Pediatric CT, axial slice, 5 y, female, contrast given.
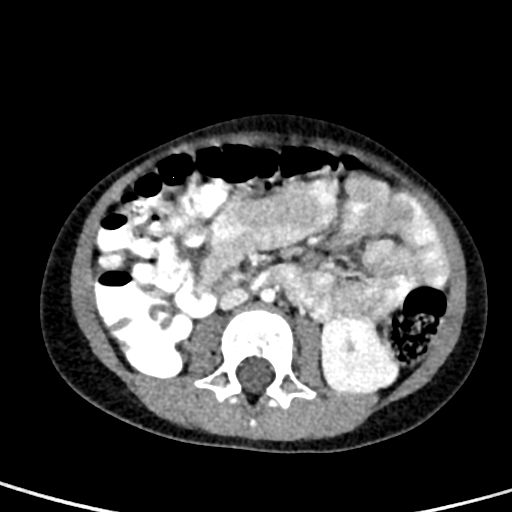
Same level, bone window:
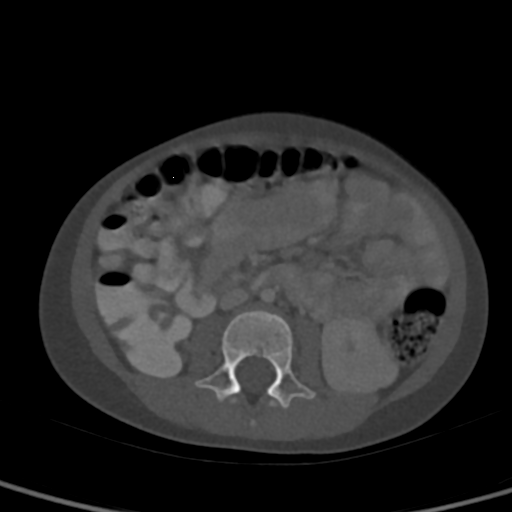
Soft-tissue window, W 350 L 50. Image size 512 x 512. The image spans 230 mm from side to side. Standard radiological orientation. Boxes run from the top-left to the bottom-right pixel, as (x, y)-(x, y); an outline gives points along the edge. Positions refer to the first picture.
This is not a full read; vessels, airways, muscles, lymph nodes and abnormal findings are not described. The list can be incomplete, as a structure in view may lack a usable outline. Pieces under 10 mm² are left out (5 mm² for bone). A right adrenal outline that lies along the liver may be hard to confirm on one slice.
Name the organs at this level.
Large intestine, small intestine and left kidney.
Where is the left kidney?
Outline (336, 317) (357, 318) (368, 322) (374, 328) (386, 352) (398, 368) (396, 378) (389, 386) (369, 393) (345, 393) (327, 383) (321, 362) (322, 332) (323, 325).
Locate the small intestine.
Outline (363, 171) (416, 197) (441, 237) (450, 268) (443, 286) (419, 282) (407, 288) (377, 327) (354, 315) (333, 315) (319, 322) (304, 308) (293, 305) (277, 285) (256, 292) (248, 291) (247, 283) (253, 276) (284, 262) (299, 262) (350, 279) (366, 274) (366, 266) (352, 251) (314, 233) (282, 247) (247, 254) (239, 263) (246, 273) (244, 282) (223, 293) (215, 309) (203, 317) (186, 313) (156, 284) (155, 268) (164, 231) (192, 180) (203, 178) (249, 196) (262, 197) (285, 182) (325, 177) (336, 177) (344, 182) (351, 174).
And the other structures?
- Large intestine: outline (226, 142) (332, 148) (357, 155) (364, 167) (347, 174) (289, 179) (265, 194) (248, 193) (203, 176) (192, 178) (164, 226) (157, 247) (153, 281) (158, 290) (190, 319) (193, 329) (175, 345) (183, 362) (176, 375) (162, 378) (143, 373) (128, 362) (98, 311) (94, 281) (98, 224) (115, 198) (160, 157) (187, 147); outline (421, 284) (436, 286) (445, 292) (448, 300) (447, 312) (425, 355) (415, 365) (404, 366) (396, 362) (387, 350) (382, 337) (382, 326) (402, 296)
- Bones: outline (253, 310) (276, 314) (289, 326) (292, 339) (290, 369) (297, 381) (315, 393) (312, 398) (295, 396) (286, 408) (277, 401) (274, 406) (269, 405) (273, 398) (266, 390) (276, 378) (276, 372) (270, 361) (260, 354) (246, 356) (235, 367) (235, 376) (240, 385) (236, 394) (239, 400) (236, 403) (231, 403) (227, 397) (220, 401) (213, 390) (195, 384) (197, 380) (212, 375) (224, 363) (222, 337) (229, 323) (238, 314)
- Skin surface: outline (259, 113) (291, 113) (320, 118) (352, 128) (380, 142) (445, 196) (477, 246) (485, 273) (487, 317) (476, 361) (461, 386) (440, 409) (400, 435) (333, 453) (274, 453) (177, 441) (135, 427) (94, 406) (66, 383) (48, 355) (39, 314) (42, 279) (54, 241) (83, 196) (109, 173) (150, 150) (199, 128)